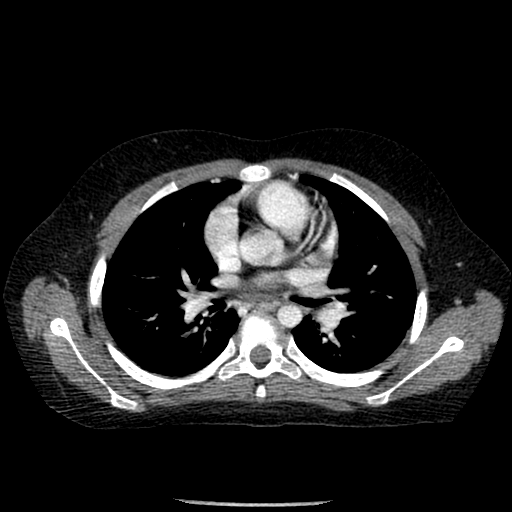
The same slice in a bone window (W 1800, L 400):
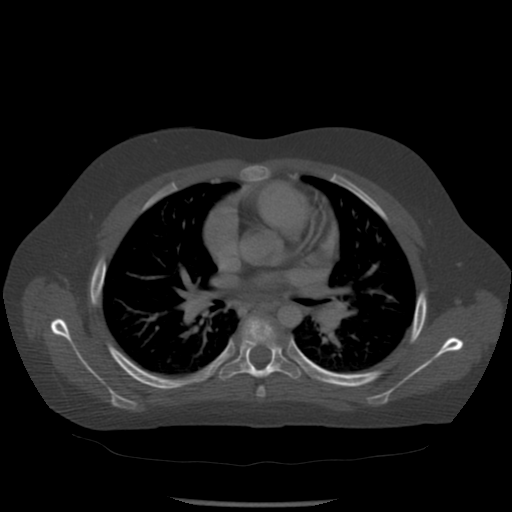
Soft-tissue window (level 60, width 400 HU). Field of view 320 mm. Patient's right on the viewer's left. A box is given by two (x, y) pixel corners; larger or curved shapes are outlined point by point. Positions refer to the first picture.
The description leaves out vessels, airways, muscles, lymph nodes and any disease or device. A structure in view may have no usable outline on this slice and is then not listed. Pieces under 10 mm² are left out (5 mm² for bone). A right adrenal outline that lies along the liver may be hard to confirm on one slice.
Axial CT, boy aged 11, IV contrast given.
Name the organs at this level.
Vertebral canal, right lung, left lung, heart and esophagus.
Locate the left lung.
Outline (305, 176) (336, 184) (368, 206) (393, 235) (411, 271) (415, 286) (411, 322) (388, 354) (362, 369) (335, 371) (323, 367) (311, 359) (294, 338) (293, 330) (308, 317) (321, 344) (332, 344) (341, 357) (342, 344) (336, 331) (344, 319) (358, 312) (350, 304) (348, 297) (354, 293) (349, 285) (332, 287) (328, 283) (340, 258) (338, 220) (330, 200) (319, 189) (304, 182) (302, 178) with a hole (376, 262) (380, 264) (378, 268) (365, 278) (364, 273) with a hole (370, 287) (381, 288) (396, 301) (387, 302) (380, 294) (368, 294) (366, 291); area 45.0 cm².
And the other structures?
- Vertebral canal: (251, 348)-(269, 363)
- Right lung: outline (203, 182) (234, 182) (238, 186) (215, 202) (203, 220) (201, 239) (217, 269) (209, 277) (208, 287) (202, 288) (199, 276) (193, 280) (186, 268) (177, 264) (182, 286) (173, 289) (182, 301) (175, 307) (183, 313) (181, 324) (187, 327) (179, 336) (186, 340) (200, 333) (201, 345) (193, 356) (196, 358) (208, 341) (207, 334) (212, 331) (212, 319) (217, 314) (232, 310) (237, 326) (219, 353) (194, 371) (151, 371) (133, 359) (108, 328) (103, 305) (106, 273) (120, 243) (142, 214) (163, 198) with a hole (127, 271) (164, 277) (141, 280) (129, 276) with a hole (119, 299) (130, 307) (145, 313) (128, 312) (118, 301) with a hole (156, 311) (166, 313) (151, 322) (138, 336) (136, 333) (144, 323) (137, 320); area 58.2 cm²
- Heart: outline (267, 179) (285, 179) (306, 186) (326, 203) (335, 222) (337, 245) (331, 264) (323, 275) (305, 285) (281, 289) (238, 286) (223, 274) (208, 249) (205, 223) (212, 209) (236, 189); area 46.2 cm²
- Esophagus: (255, 300)-(279, 311)
- Bone: outline (56, 318) (61, 318) (67, 324) (72, 342) (89, 367) (100, 378) (102, 378) (106, 384) (119, 396) (128, 400) (135, 401) (136, 404) (132, 409) (125, 409) (114, 405) (111, 401) (112, 396) (108, 388) (81, 362) (70, 342) (63, 336) (58, 336) (52, 333) (50, 329) (50, 323); (90, 259)-(105, 304); outline (230, 340) (233, 342) (234, 346) (233, 353) (223, 361) (211, 375) (202, 380) (192, 381) (185, 383) (179, 387) (168, 389) (156, 388) (133, 378) (113, 358) (109, 350) (109, 347) (111, 345) (133, 364) (154, 376) (168, 380) (188, 380) (201, 374) (222, 353); outline (172, 183) (175, 185) (176, 189) (163, 195) (146, 208) (142, 208) (153, 195); outline (251, 316) (268, 321) (275, 335) (273, 342) (281, 348) (281, 354) (298, 367) (299, 364) (289, 356) (287, 351) (290, 338) (309, 360) (325, 370) (338, 374) (374, 371) (379, 374) (373, 380) (357, 386) (338, 386) (314, 379) (301, 367) (299, 368) (301, 373) (295, 379) (288, 378) (281, 371) (274, 371) (260, 377) (242, 372) (221, 379) (220, 370) (240, 354) (242, 329) (246, 320) with a hole (259, 343) (264, 344) (271, 351) (270, 362) (260, 370) (249, 360) (250, 350); (240, 165)-(269, 181); (257, 386)-(265, 396); outline (334, 174) (352, 183) (368, 195) (383, 210) (387, 218) (383, 217) (351, 190) (335, 181) (332, 181) (330, 178); outline (452, 336) (460, 339) (463, 342) (463, 346) (461, 349) (457, 351) (444, 352) (435, 359) (433, 359) (426, 366) (403, 381) (398, 387) (393, 389) (389, 393) (387, 400) (385, 402) (376, 404) (368, 401) (367, 399) (369, 397) (381, 394) (389, 390) (398, 382) (403, 380) (417, 367) (427, 360) (429, 360) (443, 343); outline (421, 293) (423, 293) (426, 301) (425, 320) (419, 335) (414, 341) (411, 341) (410, 339) (414, 321) (414, 314) (416, 310) (416, 303)
- Body surface (skin): outline (173, 128) (212, 130) (253, 139) (274, 138) (318, 128) (356, 129) (405, 146) (427, 165) (464, 222) (510, 268) (510, 297) (495, 345) (477, 383) (452, 417) (437, 423) (394, 427) (162, 425) (141, 429) (95, 429) (68, 419) (50, 406) (22, 359) (2, 298) (2, 287) (12, 259) (25, 238) (98, 157) (136, 136)